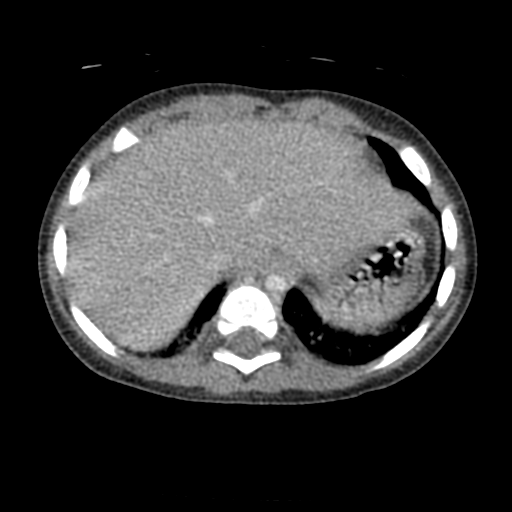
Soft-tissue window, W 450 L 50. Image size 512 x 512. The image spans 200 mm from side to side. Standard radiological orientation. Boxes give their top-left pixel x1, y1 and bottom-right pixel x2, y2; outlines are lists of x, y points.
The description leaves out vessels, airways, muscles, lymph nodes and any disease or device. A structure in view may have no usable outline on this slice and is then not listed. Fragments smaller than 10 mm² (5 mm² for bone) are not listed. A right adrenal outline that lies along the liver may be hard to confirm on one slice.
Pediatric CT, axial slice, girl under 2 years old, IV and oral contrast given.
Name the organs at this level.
Liver, right lung, spinal canal, esophagus, left lung, stomach and heart.
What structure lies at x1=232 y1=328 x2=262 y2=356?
Spinal canal.
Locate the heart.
At x1=354 y1=142 x2=383 y2=180.
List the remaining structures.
- Liver: outline [212, 118, 292, 122, 335, 134, 351, 144, 351, 163, 357, 175, 365, 182, 382, 182, 395, 190, 409, 202, 414, 213, 321, 276, 282, 250, 268, 251, 261, 260, 248, 265, 226, 263, 171, 338, 151, 348, 127, 345, 111, 337, 92, 319, 74, 289, 70, 247, 78, 208, 94, 179, 138, 142, 175, 124]
- Right lung: x1=198 y1=292 x2=221 y2=318
- Esophagus: x1=267 y1=254 x2=294 y2=271
- Left lung: outline [294, 289, 305, 297, 321, 323, 336, 332, 344, 332, 354, 336, 379, 336, 392, 332, 400, 332, 400, 335, 391, 345, 366, 361, 341, 362, 327, 357, 305, 344, 294, 327, 284, 317, 284, 300, 287, 294]; outline [374, 139, 387, 144, 395, 151, 404, 165, 426, 190, 429, 197, 428, 204, 421, 202, 408, 190, 399, 187, 394, 183, 386, 164, 372, 144, 372, 141]
- Stomach: outline [402, 225, 413, 229, 422, 245, 420, 268, 405, 302, 391, 319, 381, 325, 364, 330, 346, 326, 324, 300, 319, 288, 321, 279, 384, 234]
- Skeleton: x1=53 y1=225 x2=66 y2=273; x1=69 y1=166 x2=89 y2=204; outline [73, 305, 114, 346, 115, 355, 105, 352, 84, 332, 73, 315]; x1=113 y1=128 x2=138 y2=151; outline [220, 351, 227, 351, 245, 360, 250, 360, 256, 356, 267, 352, 277, 352, 280, 356, 278, 359, 274, 361, 265, 363, 248, 373, 245, 373, 231, 364, 216, 359, 214, 357, 214, 353]; x1=218 y1=285 x2=277 y2=338; outline [427, 322, 428, 325, 423, 335, 413, 347, 391, 363, 383, 367, 374, 368, 381, 362, 384, 356, 389, 351, 421, 325]; x1=400 y1=147 x2=430 y2=185; x1=437 y1=266 x2=454 y2=305; x1=442 y1=207 x2=457 y2=249
- Outer skin contour: outline [201, 82, 277, 89, 320, 89, 362, 98, 395, 112, 411, 123, 443, 159, 463, 193, 471, 216, 477, 253, 476, 277, 471, 298, 455, 330, 435, 355, 415, 372, 383, 388, 322, 403, 256, 405, 195, 402, 157, 395, 103, 377, 85, 365, 61, 338, 46, 307, 37, 264, 42, 219, 60, 175, 93, 132, 128, 103, 156, 90]